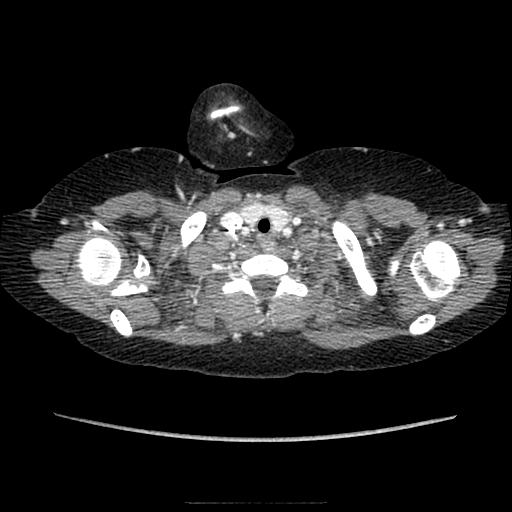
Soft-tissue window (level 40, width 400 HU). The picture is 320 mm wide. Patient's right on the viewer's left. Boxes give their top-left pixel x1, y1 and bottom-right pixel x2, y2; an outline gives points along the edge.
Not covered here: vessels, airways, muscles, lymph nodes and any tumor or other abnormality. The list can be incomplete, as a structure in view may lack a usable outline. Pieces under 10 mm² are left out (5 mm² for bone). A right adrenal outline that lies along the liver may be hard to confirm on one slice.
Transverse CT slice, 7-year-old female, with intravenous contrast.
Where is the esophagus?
At x1=261 y1=235 x2=279 y2=249.
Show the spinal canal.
Outline [262, 276, 267, 276, 275, 280, 276, 284, 275, 289, 273, 291, 269, 293, 260, 293, 252, 287, 253, 280].
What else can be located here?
- Bones: outline [97, 237, 110, 242, 119, 253, 119, 269, 116, 276, 106, 284, 95, 284, 89, 282, 83, 277, 82, 269, 79, 265, 81, 263, 79, 260, 82, 248, 89, 240]; outline [115, 309, 119, 310, 128, 320, 131, 328, 131, 333, 128, 335, 124, 335, 121, 333, 113, 324, 110, 318, 110, 314]; outline [127, 280, 129, 280, 128, 283, 131, 286, 134, 285, 138, 287, 140, 284, 143, 284, 146, 287, 146, 290, 137, 293, 129, 293, 126, 295, 113, 295, 111, 291, 114, 290, 123, 281]; x1=134 y1=256 x2=149 y2=278; outline [197, 212, 201, 212, 205, 215, 205, 223, 201, 231, 189, 243, 184, 245, 181, 234, 181, 226, 190, 216]; x1=212 y1=110 x2=223 y2=117; outline [233, 280, 244, 280, 248, 282, 251, 286, 252, 292, 247, 293, 241, 288, 239, 288, 231, 293, 224, 293, 222, 287, 227, 282]; outline [261, 254, 270, 254, 285, 262, 287, 265, 287, 271, 284, 274, 296, 281, 297, 283, 303, 284, 307, 289, 305, 295, 298, 296, 286, 292, 279, 293, 277, 295, 273, 288, 280, 283, 283, 275, 282, 274, 254, 274, 247, 273, 244, 271, 242, 263, 256, 255]; outline [337, 222, 342, 223, 346, 226, 354, 234, 360, 245, 365, 268, 376, 287, 376, 290, 372, 295, 366, 293, 362, 289, 358, 283, 353, 268, 345, 257, 345, 254, 342, 249, 338, 245, 338, 242, 333, 232, 334, 225]; x1=391 y1=261 x2=398 y2=272; outline [432, 241, 440, 241, 447, 244, 456, 255, 459, 267, 459, 275, 453, 280, 451, 290, 433, 299, 429, 298, 422, 290, 410, 267, 414, 254, 416, 252, 422, 254, 425, 247]; outline [425, 314, 429, 314, 434, 317, 435, 321, 433, 325, 428, 330, 421, 333, 412, 333, 410, 331, 411, 324, 420, 316]
- Skin surface: outline [218, 84, 234, 84, 245, 89, 283, 121, 291, 132, 298, 154, 347, 146, 406, 153, 430, 163, 455, 182, 502, 206, 510, 215, 511, 271, 510, 297, 499, 318, 465, 342, 406, 365, 301, 373, 277, 378, 241, 378, 131, 365, 109, 359, 16, 301, 1, 286, 1, 221, 34, 205, 65, 176, 97, 156, 131, 147, 181, 149, 186, 143, 196, 100, 206, 89]